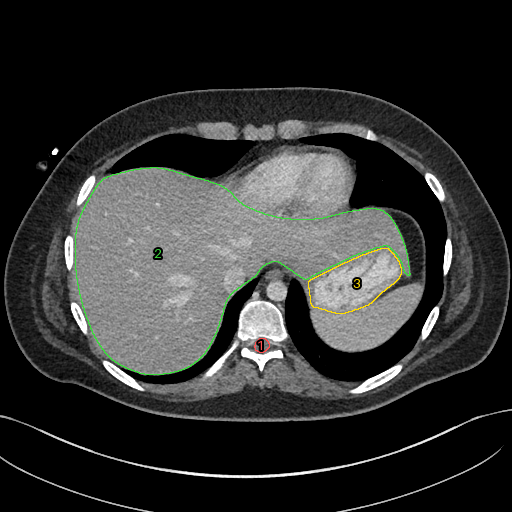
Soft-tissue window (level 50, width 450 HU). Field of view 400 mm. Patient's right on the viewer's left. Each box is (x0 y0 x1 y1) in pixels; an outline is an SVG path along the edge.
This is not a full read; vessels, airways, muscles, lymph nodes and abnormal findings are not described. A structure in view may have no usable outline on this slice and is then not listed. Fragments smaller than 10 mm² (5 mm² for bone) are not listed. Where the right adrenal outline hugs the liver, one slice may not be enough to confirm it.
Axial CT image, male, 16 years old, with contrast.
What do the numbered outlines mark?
1: spinal canal
2: liver
3: stomach
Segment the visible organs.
Spinal canal: (254 338 269 352)
Right lung: outline M170 134H183L207 140H248L252 145L230 167L218 175H195L166 165H140L120 171L113 170L114 165L133 150Z; outline M252 281L255 282L254 287L251 294L244 301L239 310L237 315V325L231 340L224 351L210 365L196 375L183 381L155 383L144 379V377L148 376H168L171 374H177L191 368L201 361L216 341L224 321V314L228 303L238 292Z
Left lung: outline M321 134H350L388 148L423 177L437 199L445 221L441 296L427 314L413 346L386 369L363 379H335L325 375L298 350L286 324V297L290 284L296 281L301 287L313 332L327 347L346 354L367 352L392 338L420 304L426 289V240L420 224L407 211L377 203L359 207L351 203L358 177L356 160L339 147L303 140Z
Heart: outline M284 145L335 148L350 159L354 181L341 208L322 216L290 217L261 211L239 199L235 190L238 183L267 155Z
Esophagus: (265 269 283 279)
Liver: outline M150 167L173 170L219 184L244 205L282 218L313 219L366 208L383 210L401 235L410 274L404 272L399 258L386 245L354 255L307 279L272 261L229 296L217 331L197 361L184 369L163 374H144L128 369L104 352L86 318L76 278L75 233L88 198L103 178Z
Spleen: outline M411 284H418L421 288L413 310L387 339L373 347L359 351L338 349L328 344L316 330L311 317L313 309L337 315L348 314L371 306L393 291Z
Stomach: outline M380 248H388L394 254L399 261L401 274L371 303L345 313H335L311 305L308 288L310 279Z
Bones: (64 236 73 269); outline M72 303L77 304L83 314L86 322L85 333L80 328L72 313Z; outline M91 176H93L94 178V183L85 199L78 204L77 200L80 190L86 180Z; outline M105 361L113 364L132 378L142 389L132 387L110 373L103 363Z; outline M234 344H236L235 347L224 359L220 367L211 375H206L210 368Z; (238 301 286 342); outline M243 348H247L250 351L257 354H264L270 351L280 350L282 356L280 358H270L266 361L263 368L260 370L258 364L253 359L249 357H244L241 354Z; outline M397 365L401 366L400 370L392 378L382 384L359 393L352 391L366 380Z; (367 131 372 138); outline M436 307L438 309L437 318L429 333L424 338H422V329L424 324L432 310Z; outline M428 173L431 174L439 182L443 191V199H439L428 184L426 180V174Z; (444 240 451 273)
Skin surface: outline M215 88H331L365 94L412 114L455 151L487 201L510 251V303L491 350L476 365L355 415L310 421H213L143 411L80 385L53 379L28 360L10 326L2 297V277L18 227L53 170L97 124L113 114L158 96Z